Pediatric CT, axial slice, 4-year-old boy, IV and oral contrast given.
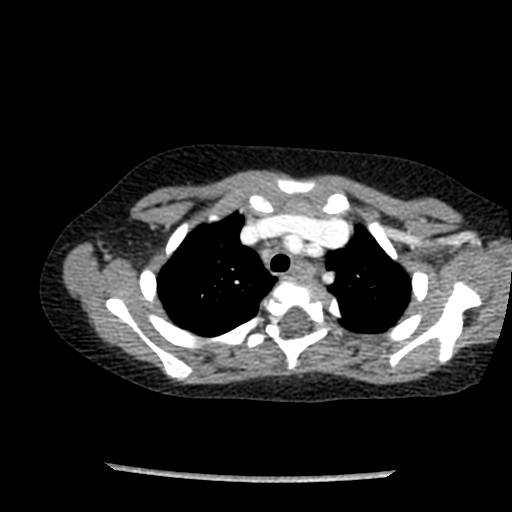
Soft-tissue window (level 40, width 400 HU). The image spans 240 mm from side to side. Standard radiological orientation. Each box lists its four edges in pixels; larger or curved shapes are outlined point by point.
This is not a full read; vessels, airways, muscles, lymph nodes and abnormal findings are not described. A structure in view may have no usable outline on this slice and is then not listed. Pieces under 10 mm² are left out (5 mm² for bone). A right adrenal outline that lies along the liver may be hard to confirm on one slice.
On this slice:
[{"structure": "right lung", "location": ["outline (234, 214) (241, 219) (237, 233) (239, 244) (256, 254) (272, 281) (248, 319) (220, 333) (205, 335) (181, 325) (172, 317) (160, 296) (158, 281) (164, 267) (193, 232) (210, 228)"]},
{"structure": "thymus", "location": ["outline (293, 198) (305, 198) (311, 201) (323, 212) (323, 216) (317, 216) (301, 212) (279, 213) (282, 206) (287, 201)"]},
{"structure": "vertebral canal", "location": ["outline (293, 310) (302, 311) (309, 320) (309, 328) (302, 335) (289, 336) (282, 329) (282, 320) (284, 316) (288, 312)"]},
{"structure": "esophagus", "location": ["left=290, top=258, right=313, bottom=281"]},
{"structure": "left lung", "location": ["outline (359, 226) (404, 271) (409, 280) (406, 306) (394, 323) (383, 331) (363, 332) (345, 326) (341, 321) (338, 300) (329, 289) (336, 272) (327, 267) (328, 257) (335, 250) (344, 248)"]},
{"structure": "bone", "location": ["outline (111, 298) (121, 300) (141, 333) (154, 345) (186, 365) (191, 370) (190, 372) (184, 377) (170, 375) (166, 371) (160, 357) (142, 337) (129, 324) (109, 310) (106, 305) (106, 302)", "left=140, top=270, right=155, bottom=300", "outline (151, 315) (157, 316) (173, 326) (188, 333) (194, 338) (194, 345) (192, 347) (176, 345) (166, 339) (155, 328) (150, 320)", "left=166, top=224, right=187, bottom=253", "outline (254, 319) (257, 320) (254, 326) (246, 333) (239, 343) (232, 344) (213, 340) (214, 338) (221, 336)", "left=248, top=334, right=263, bottom=347", "left=250, top=195, right=272, bottom=212", "outline (268, 325) (275, 325) (278, 329) (278, 337) (285, 341) (302, 338) (322, 328) (325, 328) (327, 331) (324, 336) (306, 346) (297, 355) (296, 362) (291, 368) (289, 367) (288, 357) (285, 352) (279, 346) (275, 339) (266, 331) (266, 327)", "outline (283, 282) (290, 282) (296, 286) (306, 288) (309, 293) (309, 302) (315, 303) (318, 301) (321, 303) (321, 311) (323, 318) (320, 322) (312, 319) (305, 309) (297, 304) (290, 306) (279, 316) (274, 315) (268, 309) (267, 305) (270, 300) (273, 300) (276, 303) (281, 302) (274, 295) (274, 291)", "left=278, top=180, right=313, bottom=193", "left=323, top=194, right=348, bottom=214", "left=330, top=302, right=339, bottom=315", "left=369, top=222, right=396, bottom=258", "outline (458, 282) (461, 282) (472, 290) (478, 296) (480, 303) (466, 308) (461, 313) (462, 328) (454, 342) (451, 355) (444, 361) (439, 359) (441, 342) (437, 337) (434, 337) (415, 346) (392, 365) (390, 363) (390, 357) (392, 355) (426, 332) (440, 319) (445, 304) (452, 294) (454, 285)", "left=391, top=315, right=420, bottom=340", "left=412, top=272, right=427, bottom=300"]},
{"structure": "body surface (skin)", "location": ["outline (206, 143) (344, 150) (405, 158) (445, 173) (506, 211) (510, 215) (510, 304) (493, 349) (477, 379) (461, 391) (439, 397) (319, 403) (192, 399) (165, 395) (136, 385) (100, 367) (67, 344) (48, 320) (40, 298) (42, 269) (58, 236) (73, 219) (138, 164) (173, 148)"]}]